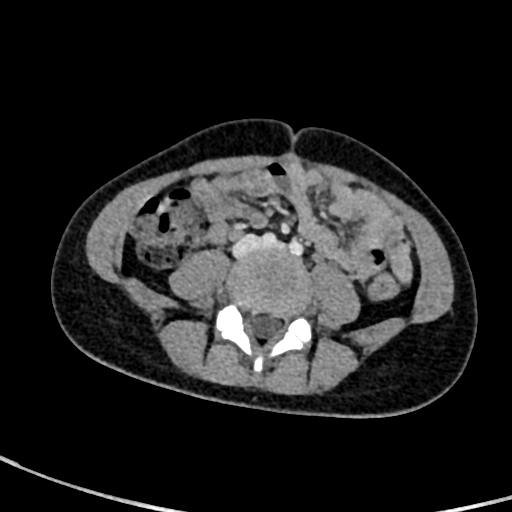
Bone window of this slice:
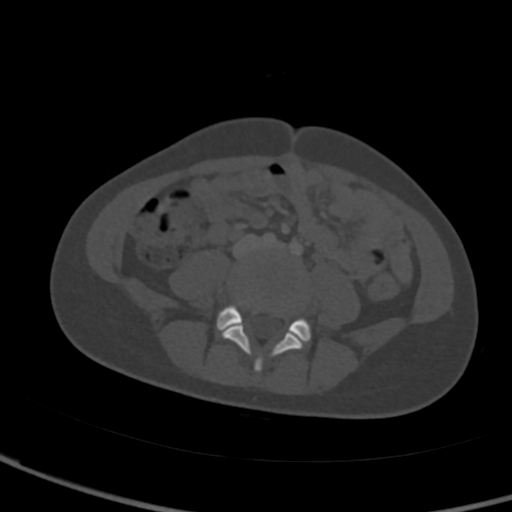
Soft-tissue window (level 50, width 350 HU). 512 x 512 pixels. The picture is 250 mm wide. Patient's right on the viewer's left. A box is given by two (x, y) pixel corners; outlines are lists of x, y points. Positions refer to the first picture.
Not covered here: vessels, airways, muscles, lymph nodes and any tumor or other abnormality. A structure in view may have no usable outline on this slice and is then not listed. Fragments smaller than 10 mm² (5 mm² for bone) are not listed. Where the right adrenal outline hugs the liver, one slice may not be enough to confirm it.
Axial CT, girl, 5 years old, with contrast.
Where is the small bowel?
Outline (273, 161) (297, 162) (313, 168) (329, 180) (367, 190) (381, 198) (401, 217) (410, 241) (412, 276) (409, 283) (400, 281) (389, 261) (363, 280) (317, 252) (313, 244) (297, 232) (298, 214) (279, 193) (252, 196) (243, 191) (232, 192) (231, 196) (264, 214) (268, 222) (257, 228) (246, 219) (235, 218) (229, 222) (225, 242) (210, 241) (209, 223) (198, 206) (190, 183) (196, 178) (213, 180).
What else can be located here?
Large bowel: outline (182, 187) (191, 191) (199, 219) (197, 229) (189, 236) (191, 247) (189, 254) (181, 263) (172, 267) (148, 266) (136, 253) (136, 244) (129, 231) (130, 221) (150, 196) (164, 198) (170, 191); (368, 264)-(399, 300)
Bone: outline (231, 305) (235, 307) (241, 316) (241, 323) (243, 326) (243, 331) (247, 336) (249, 342) (250, 353) (244, 351) (234, 341) (223, 337) (222, 332) (217, 327) (217, 319) (219, 313) (224, 308); (254, 358)-(261, 370); outline (298, 319) (303, 319) (308, 324) (310, 332) (309, 339) (303, 342) (302, 346) (299, 349) (289, 349) (281, 353) (272, 355) (272, 351) (275, 345) (284, 338) (289, 326)
Body surface (skin): outline (242, 118) (268, 118) (295, 126) (327, 128) (351, 136) (403, 170) (448, 220) (471, 268) (477, 326) (465, 368) (440, 397) (414, 411) (387, 417) (321, 417) (250, 409) (200, 399) (140, 381) (92, 359) (67, 337) (54, 311) (50, 281) (58, 244) (75, 211) (99, 187) (142, 160) (203, 128)